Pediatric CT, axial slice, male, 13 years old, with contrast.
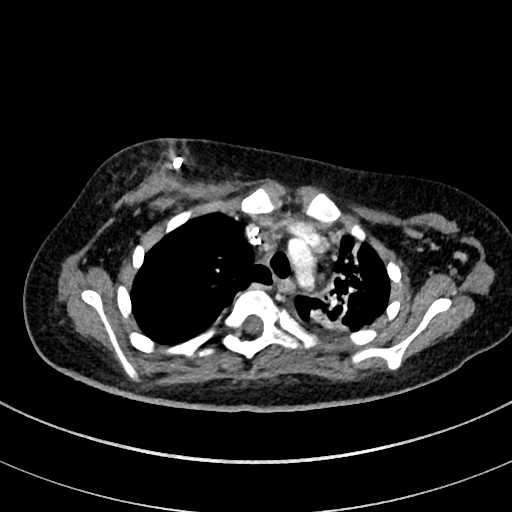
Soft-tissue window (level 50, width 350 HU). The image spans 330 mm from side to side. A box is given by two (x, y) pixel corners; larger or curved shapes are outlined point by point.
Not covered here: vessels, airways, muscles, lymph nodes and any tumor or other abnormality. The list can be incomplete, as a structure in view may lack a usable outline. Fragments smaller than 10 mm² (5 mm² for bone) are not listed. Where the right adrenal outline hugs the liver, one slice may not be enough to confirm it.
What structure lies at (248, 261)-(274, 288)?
Esophagus.
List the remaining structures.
- Right lung: outline (209, 214) (220, 214) (241, 225) (243, 239) (253, 253) (252, 262) (261, 267) (261, 278) (238, 290) (230, 303) (193, 336) (170, 343) (155, 341) (144, 332) (132, 309) (131, 296) (136, 276) (146, 255) (159, 242) (190, 220)
- Spinal canal: (245, 316)-(263, 334)
- Left lung: outline (346, 236) (353, 240) (354, 255) (364, 243) (375, 251) (384, 265) (390, 286) (383, 312) (370, 323) (357, 329) (344, 324) (340, 317) (331, 318) (326, 311) (319, 308) (312, 309) (309, 317) (304, 319) (298, 313) (294, 301) (298, 296) (316, 298) (325, 303) (329, 311) (337, 306) (346, 310) (346, 299) (338, 297) (334, 284) (341, 276) (334, 269) (334, 264) (339, 255) (342, 239)
- Bones: outline (86, 290) (94, 291) (100, 297) (102, 311) (105, 319) (113, 333) (119, 350) (133, 369) (134, 373) (132, 375) (130, 375) (127, 372) (120, 359) (116, 351) (116, 348) (112, 343) (106, 325) (100, 314) (91, 304) (87, 303) (82, 298) (81, 295); (118, 286)-(130, 316); (130, 333)-(152, 352); (133, 246)-(143, 267); (167, 212)-(189, 231); outline (209, 332) (212, 333) (210, 336) (202, 342) (190, 355) (169, 351) (171, 348) (179, 346); outline (254, 290) (262, 291) (276, 308) (280, 311) (285, 311) (297, 327) (312, 339) (313, 343) (306, 346) (302, 339) (285, 329) (277, 319) (273, 326) (282, 336) (286, 335) (292, 338) (296, 344) (294, 347) (273, 342) (255, 352) (251, 357) (230, 349) (224, 343) (224, 339) (228, 335) (235, 337) (240, 342) (251, 342) (263, 334) (264, 322) (255, 313) (247, 315) (236, 326) (229, 325) (226, 322) (238, 299) (245, 293); (241, 189)-(273, 213); (307, 194)-(339, 221); (351, 330)-(375, 344); (352, 226)-(364, 238); outline (440, 298) (449, 300) (451, 303) (449, 307) (435, 314) (426, 326) (409, 342) (401, 356) (399, 365) (397, 367) (391, 368) (384, 357) (375, 355) (366, 357) (358, 361) (354, 361) (354, 357) (364, 350) (371, 348) (386, 349) (401, 343) (417, 329) (429, 307) (437, 299); (387, 262)-(400, 282); (387, 301)-(399, 319)
- Skin surface: outline (159, 137) (213, 139) (353, 168) (420, 176) (469, 194) (511, 231) (510, 336) (450, 375) (413, 391) (358, 405) (287, 413) (220, 413) (162, 407) (116, 397) (59, 373) (39, 355) (26, 328) (23, 294) (30, 264) (46, 237) (104, 162) (132, 144)